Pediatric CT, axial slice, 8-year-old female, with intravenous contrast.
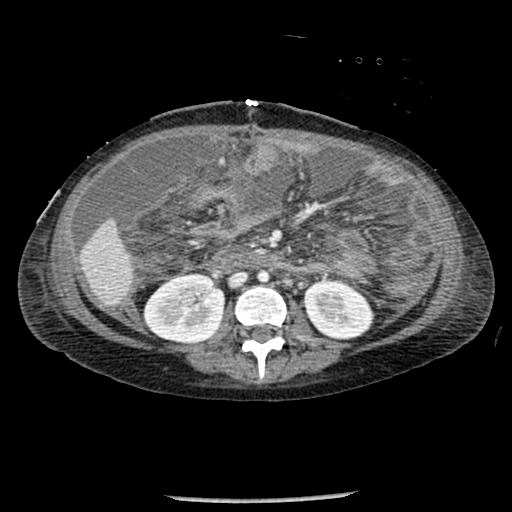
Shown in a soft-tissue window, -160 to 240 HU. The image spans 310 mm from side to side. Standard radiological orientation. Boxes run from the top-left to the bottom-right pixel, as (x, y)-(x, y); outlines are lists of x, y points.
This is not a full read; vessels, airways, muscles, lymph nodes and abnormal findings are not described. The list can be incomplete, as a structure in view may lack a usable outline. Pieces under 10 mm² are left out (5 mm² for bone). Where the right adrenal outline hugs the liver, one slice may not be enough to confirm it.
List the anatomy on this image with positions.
- Liver: outline (109, 218) (116, 224) (118, 236) (125, 248) (132, 270) (129, 289) (117, 304) (111, 306) (99, 301) (92, 291) (79, 257) (82, 247)
- Right kidney: outline (184, 274) (205, 275) (224, 294) (223, 312) (217, 329) (209, 338) (196, 342) (164, 338) (155, 333) (144, 318) (144, 309) (150, 296) (167, 281)
- Duodenum: (209, 247)-(280, 272)
- Left kidney: outline (323, 280) (343, 282) (367, 301) (373, 316) (367, 330) (355, 337) (335, 338) (323, 333) (314, 325) (306, 311) (304, 297) (312, 284)
- Bone: (236, 287)-(286, 326); outline (276, 337) (280, 337) (283, 340) (283, 343) (280, 349) (277, 350) (272, 348) (266, 354) (264, 360) (264, 373) (263, 376) (260, 377) (257, 357) (251, 350) (244, 351) (242, 349) (242, 346) (247, 340) (254, 340) (262, 344)
- Body surface (skin): outline (224, 100) (277, 102) (325, 114) (387, 136) (432, 167) (474, 221) (489, 253) (495, 290) (489, 316) (481, 330) (455, 351) (393, 377) (340, 393) (288, 401) (199, 399) (147, 391) (92, 371) (40, 341) (29, 329) (20, 309) (18, 269) (26, 242) (56, 191) (88, 156) (127, 130) (168, 110)